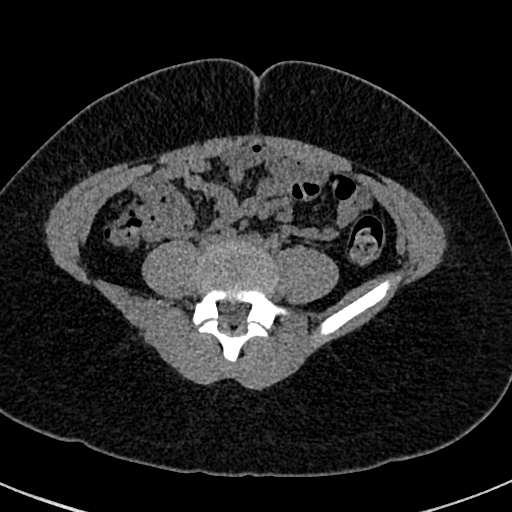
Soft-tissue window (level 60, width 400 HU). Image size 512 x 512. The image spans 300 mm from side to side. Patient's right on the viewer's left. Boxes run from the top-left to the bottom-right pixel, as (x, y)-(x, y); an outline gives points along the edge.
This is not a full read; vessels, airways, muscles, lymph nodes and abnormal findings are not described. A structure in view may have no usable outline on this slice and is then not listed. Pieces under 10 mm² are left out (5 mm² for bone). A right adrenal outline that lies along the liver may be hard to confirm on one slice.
CT, axial slice, boy, 8 years old.
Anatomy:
- Large intestine: (101, 204)-(141, 250); (345, 214)-(385, 266)
- Small intestine: outline (250, 143) (262, 143) (309, 166) (350, 176) (372, 195) (373, 207) (358, 215) (329, 241) (296, 236) (289, 224) (272, 216) (262, 219) (243, 216) (208, 233) (206, 229) (217, 211) (215, 204) (203, 192) (186, 187) (175, 177) (171, 181) (192, 206) (196, 217) (194, 225) (199, 235) (153, 242) (144, 240) (144, 223) (132, 205) (131, 188) (137, 179) (171, 161) (206, 158) (210, 171) (203, 172) (201, 176) (224, 185) (241, 203) (256, 192) (258, 179) (266, 175) (266, 163) (247, 170) (241, 183) (236, 185) (229, 180) (220, 156)
- Bones: outline (214, 290) (225, 293) (223, 298) (215, 301) (217, 310) (215, 320) (217, 322) (217, 330) (229, 337) (239, 337) (248, 332) (247, 327) (249, 322) (247, 318) (252, 304) (239, 299) (237, 297) (239, 292) (260, 292) (274, 306) (282, 309) (284, 313) (276, 313) (269, 327) (262, 325) (267, 334) (265, 336) (255, 335) (248, 338) (240, 346) (236, 358) (232, 361) (224, 356) (222, 343) (215, 335) (199, 330) (206, 322) (213, 318) (204, 319) (198, 324) (193, 320) (197, 304); outline (384, 282) (387, 282) (388, 286) (385, 291) (385, 294) (378, 301) (356, 314) (333, 331) (328, 333) (322, 333) (322, 324) (329, 317)
- Skin surface: outline (206, 58) (234, 60) (256, 70) (279, 62) (300, 60) (354, 74) (387, 90) (419, 112) (444, 135) (474, 172) (510, 233) (511, 384) (497, 405) (455, 442) (420, 457) (347, 475) (219, 477) (176, 473) (123, 461) (76, 443) (44, 436) (1, 415) (1, 185) (67, 121) (93, 101) (155, 70)